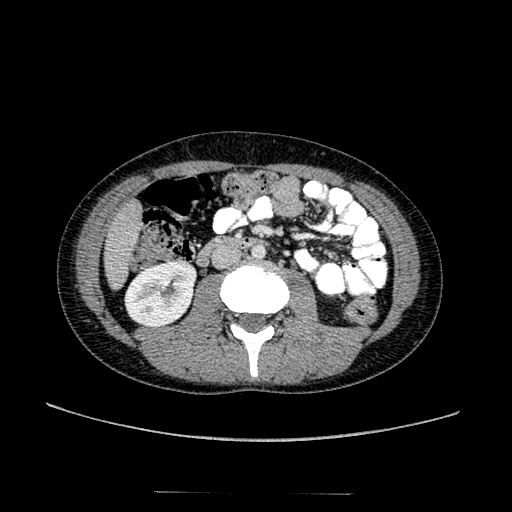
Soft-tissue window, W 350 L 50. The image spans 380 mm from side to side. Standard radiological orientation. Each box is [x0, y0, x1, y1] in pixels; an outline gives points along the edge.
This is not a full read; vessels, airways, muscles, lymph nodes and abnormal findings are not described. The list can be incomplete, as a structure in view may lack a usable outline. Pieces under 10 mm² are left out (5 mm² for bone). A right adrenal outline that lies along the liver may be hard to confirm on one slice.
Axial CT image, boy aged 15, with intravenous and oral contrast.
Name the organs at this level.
Liver, right kidney, large intestine, duodenum and small intestine.
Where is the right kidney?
Outline 171,261 188,262 196,270 189,306 170,323 161,326 143,325 131,318 126,310 124,299 126,290 134,278 146,268; 20.1 cm².
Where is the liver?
Outline 133,197 141,205 143,211 142,222 125,281 119,289 112,289 108,281 104,260 106,235 117,212; 12.8 cm².
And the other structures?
- Large intestine: outline 201,172 211,175 215,187 203,194 200,205 185,224 196,248 193,260 165,259 133,272 131,264 146,215 142,190 160,178; outline 258,168 274,172 277,175 277,179 264,195 254,198 245,209 234,206 232,204 234,198 224,194 221,191 222,179 231,171 252,173; outline 365,296 375,296 377,299 378,317 375,322 370,326 365,326 360,323 346,320 343,315 344,307 357,297; 40.3 cm²
- Duodenum: outline 220,235 231,238 254,237 267,243 269,246 266,247 263,245 252,245 248,248 243,248 230,243 223,243 216,246 213,249 209,256 207,265 198,265 196,261 199,253 214,237; 4.1 cm²
- Small intestine: outline 284,176 294,176 302,183 317,181 330,189 343,190 377,221 379,240 387,250 388,260 381,290 332,297 318,288 313,272 297,262 292,251 299,246 305,246 323,262 354,262 349,252 352,244 349,238 309,228 326,211 326,207 314,199 307,201 299,218 274,215 268,220 227,232 213,229 216,208 227,205 247,212 256,199 271,195; 47.1 cm²
- Bones: outline 247,265 260,267 266,273 274,273 286,285 289,297 287,302 277,311 273,313 235,312 222,300 220,289 225,277 237,268; outline 232,324 250,333 257,333 268,326 271,326 274,329 272,336 260,346 257,359 257,375 255,376 253,376 250,373 249,357 245,344 241,339 237,338 233,334 231,330
- Skin surface: outline 224,131 293,136 339,150 376,169 417,208 429,226 439,252 441,298 429,331 403,360 361,383 319,393 250,391 190,395 129,379 99,361 78,339 60,302 56,266 62,235 80,201 110,172 152,148 186,136